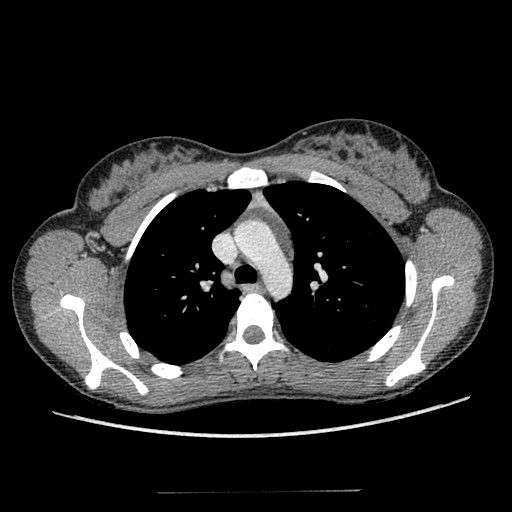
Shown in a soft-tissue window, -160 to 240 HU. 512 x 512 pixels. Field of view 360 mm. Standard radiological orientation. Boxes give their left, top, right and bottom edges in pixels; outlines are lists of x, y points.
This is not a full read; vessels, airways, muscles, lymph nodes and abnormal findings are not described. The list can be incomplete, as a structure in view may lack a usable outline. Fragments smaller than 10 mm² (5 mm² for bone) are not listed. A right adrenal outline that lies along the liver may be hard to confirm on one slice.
Transverse CT slice, 16 y, female, IV and oral contrast given.
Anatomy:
Right breast at outline (153, 137) (192, 140) (222, 152) (228, 160) (198, 161) (173, 167) (135, 189) (102, 216) (95, 219) (84, 217) (76, 201) (82, 177) (116, 149). Right lung at outline (197, 191) (211, 194) (243, 191) (249, 196) (235, 218) (211, 238) (209, 246) (214, 265) (210, 272) (204, 273) (197, 261) (189, 270) (200, 276) (199, 290) (212, 298) (220, 290) (235, 292) (236, 307) (225, 332) (213, 347) (194, 359) (174, 363) (142, 346) (133, 337) (126, 310) (126, 282) (134, 254) (152, 222) (175, 200). Spinal canal: left=243, top=326, right=263, bottom=343. The esophagus is at left=248, top=287, right=263, bottom=292. Left lung at outline (289, 182) (330, 186) (345, 194) (381, 227) (402, 262) (403, 295) (388, 328) (372, 344) (343, 359) (320, 359) (297, 347) (285, 335) (275, 308) (292, 293) (296, 245) (292, 230) (269, 201) (265, 190) with a hole (315, 261) (322, 264) (329, 278) (313, 296) (308, 284) (316, 277) (312, 268). Left breast: outline (339, 119) (366, 120) (389, 127) (410, 140) (425, 155) (436, 184) (435, 200) (428, 213) (424, 216) (413, 214) (393, 189) (360, 169) (316, 155) (271, 147) (305, 128). Bones at outline (66, 294) (79, 297) (84, 302) (82, 324) (88, 339) (107, 359) (137, 378) (146, 387) (147, 391) (145, 393) (140, 393) (133, 381) (126, 374) (112, 366) (106, 366) (101, 371) (100, 382) (96, 387) (91, 388) (86, 383) (85, 377) (91, 370) (91, 355) (81, 335) (77, 314) (73, 310) (62, 307) (60, 304) (61, 299); outline (122, 332) (127, 333) (135, 343) (138, 351) (138, 356) (136, 358) (132, 357) (124, 347) (120, 338) (120, 334); outline (169, 194) (174, 194) (173, 198) (160, 209) (148, 223) (132, 253) (129, 257) (127, 257) (126, 256) (128, 249) (132, 240) (145, 217) (159, 201); left=152, top=363, right=180, bottom=378; outline (251, 293) (258, 294) (269, 305) (272, 311) (271, 337) (279, 344) (278, 349) (267, 352) (258, 360) (255, 369) (245, 355) (237, 350) (229, 350) (227, 348) (227, 345) (236, 339) (238, 309) (242, 300) with a hole (251, 324) (258, 325) (265, 334) (265, 339) (258, 344) (248, 344) (242, 339) (241, 336) (243, 331); left=228, top=167, right=266, bottom=188; outline (313, 171) (334, 180) (344, 189) (344, 191) (327, 183) (309, 181) (311, 173); outline (397, 326) (399, 327) (399, 333) (392, 345) (378, 358) (370, 360) (371, 352) (375, 345) (391, 329); outline (444, 275) (451, 276) (454, 282) (450, 286) (442, 286) (437, 293) (436, 313) (433, 323) (421, 347) (420, 359) (424, 365) (424, 368) (416, 373) (408, 374) (400, 378) (392, 385) (387, 385) (387, 377) (392, 371) (411, 355) (428, 326) (433, 309) (433, 296) (431, 285) (436, 278); left=405, top=262, right=416, bottom=305. Skin surface: outline (342, 118) (378, 122) (408, 137) (426, 155) (439, 182) (474, 211) (487, 231) (493, 251) (489, 305) (474, 339) (452, 364) (410, 392) (381, 401) (351, 404) (321, 399) (236, 401) (171, 413) (138, 413) (80, 395) (37, 356) (24, 337) (14, 312) (12, 277) (16, 260) (35, 230) (73, 201) (82, 178) (100, 159) (131, 142) (158, 136) (187, 138) (229, 152) (250, 152) (313, 124).